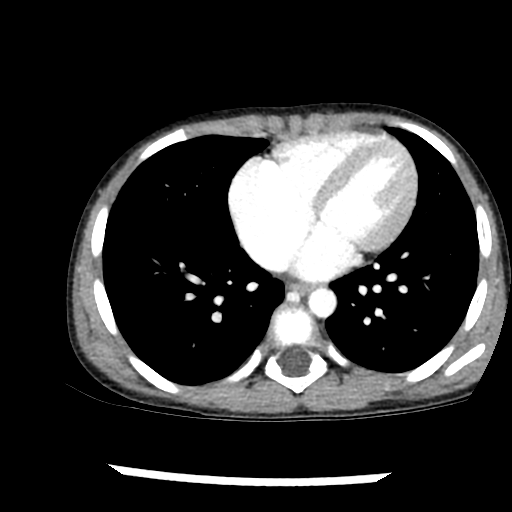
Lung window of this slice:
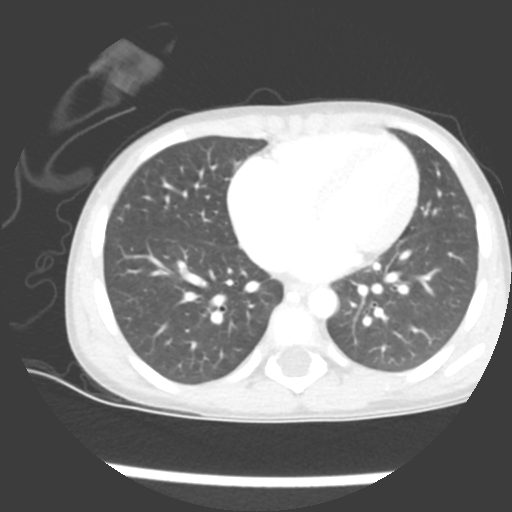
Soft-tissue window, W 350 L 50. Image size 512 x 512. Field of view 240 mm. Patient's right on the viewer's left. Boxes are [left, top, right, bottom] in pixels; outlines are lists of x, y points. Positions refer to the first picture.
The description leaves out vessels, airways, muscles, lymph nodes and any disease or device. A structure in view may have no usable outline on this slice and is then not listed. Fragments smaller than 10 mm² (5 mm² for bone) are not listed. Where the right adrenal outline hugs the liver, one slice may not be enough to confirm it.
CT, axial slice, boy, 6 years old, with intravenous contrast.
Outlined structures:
Spinal canal: [278, 346, 311, 376]. Right lung: outline 203,136 254,138 266,142 262,149 235,163 225,201 238,246 270,278 283,285 283,296 269,314 265,331 257,344 232,371 202,383 180,383 151,367 122,334 104,280 104,241 114,204 138,167 169,146 with a hole 179,259 186,263 189,271 204,279 206,285 196,286 185,280 177,270 with a hole 252,279 259,281 260,287 255,292 246,292 243,287 with a hole 185,291 192,291 198,296 192,302 183,302 with a hole 217,293 226,296 226,301 219,308 224,313 220,324 209,319 209,312 214,308 209,301. Left lung at outline 393,129 424,140 455,173 475,217 477,271 473,294 453,334 418,365 402,371 383,371 353,361 333,341 326,321 340,307 332,284 363,268 379,270 382,267 378,260 380,256 404,231 418,205 420,175 416,161 406,145 391,132 with a hole 433,269 435,271 426,282 432,289 430,293 418,277 with a hole 391,271 397,271 400,281 410,288 406,294 399,293 392,284 383,281 with a hole 356,283 364,283 368,286 368,293 363,303 357,293 with a hole 373,283 382,284 384,289 380,294 369,289 with a hole 376,305 387,315 385,322 373,315. Heart: outline 338,131 381,134 404,147 417,174 417,192 409,217 386,247 378,251 359,250 347,271 331,280 304,280 264,268 246,252 232,221 228,193 235,175 251,158 271,156 275,146 282,142. The esophagus is at [290, 282, 314, 296]. The skeleton is at [91, 208, 107, 255]; outline 96,280 102,285 107,297 114,321 115,333 112,333 106,327 99,314 93,292 94,283; outline 131,357 141,361 164,379 170,382 177,389 177,391 166,391 153,384 134,367 130,361; outline 180,129 183,131 186,137 185,139 170,143 144,158 141,157 143,152 154,142; outline 257,350 259,351 260,358 253,369 247,375 237,380 229,379 248,363; outline 316,354 325,362 325,371 299,392 296,392 291,388 278,382 266,373 266,364 268,360 271,357 273,357 275,359 275,362 279,366 281,373 284,376 289,378 305,376 310,372 309,367 312,362 312,356; [274, 309, 311, 344]; [328, 346, 345, 364]; outline 403,123 413,124 433,134 447,146 453,156 454,161 452,162 448,159 417,133 402,126 401,124; outline 449,347 452,347 450,354 446,360 431,374 417,381 409,381 407,379 408,375 411,372 441,351; outline 482,343 484,345 484,350 478,357 462,366 450,375 447,375 445,373 447,368 452,363 472,348; outline 482,280 485,280 486,283 486,296 484,303 480,314 474,324 470,328 466,329 465,324 468,309 474,294; [477, 206, 491, 256]. The outer skin contour is at outline 324,102 382,104 431,122 466,152 492,194 510,238 510,302 487,363 469,393 449,405 394,415 319,421 232,421 132,401 94,379 78,359 70,341 66,287 78,224 92,193 110,167 149,134 189,116 230,108.